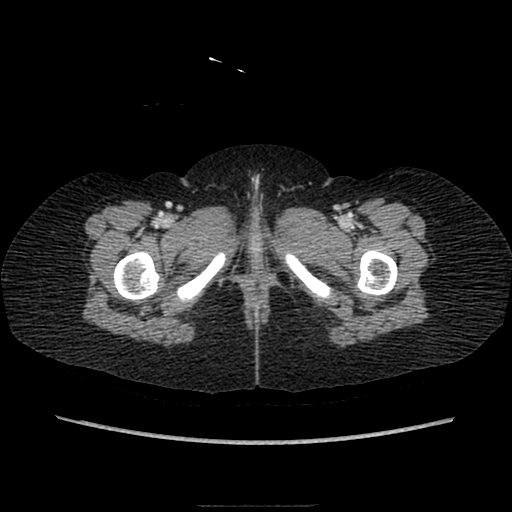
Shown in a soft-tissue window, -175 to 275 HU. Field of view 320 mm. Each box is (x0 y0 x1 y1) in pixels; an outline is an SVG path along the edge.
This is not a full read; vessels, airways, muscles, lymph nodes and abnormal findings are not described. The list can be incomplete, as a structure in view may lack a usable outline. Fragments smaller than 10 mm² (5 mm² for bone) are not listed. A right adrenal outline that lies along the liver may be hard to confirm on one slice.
Axial CT image, 7 y, girl, with intravenous contrast.
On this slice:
Right proximal femur: (114 252 158 299)
Left proximal femur: (358 251 396 294)
Other bones: outline M220 253L224 254L225 258L220 268L197 294L189 299H182L177 293L178 289L198 276Z; outline M287 254L294 256L307 271L329 288V292L325 297L318 295L312 291L296 275L286 262Z
Outer skin contour: outline M246 144L294 148L340 176L367 178L390 168L414 167L433 172L456 185L491 217L510 242V297L498 327L473 352L451 363L368 383L299 392L255 388L203 393L159 387L60 363L35 352L18 339L1 297V258L20 227L53 192L75 178L96 172L130 179L158 173L177 174L218 150Z